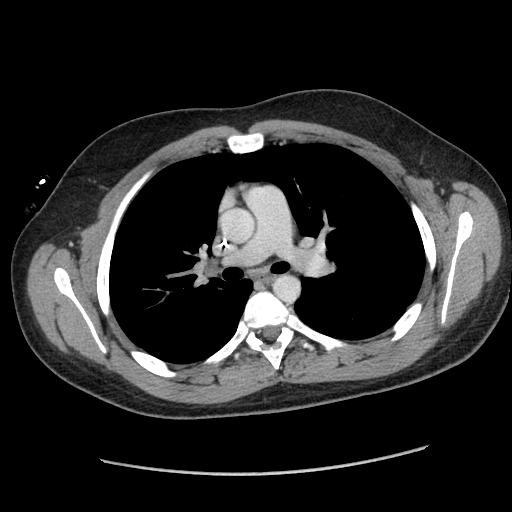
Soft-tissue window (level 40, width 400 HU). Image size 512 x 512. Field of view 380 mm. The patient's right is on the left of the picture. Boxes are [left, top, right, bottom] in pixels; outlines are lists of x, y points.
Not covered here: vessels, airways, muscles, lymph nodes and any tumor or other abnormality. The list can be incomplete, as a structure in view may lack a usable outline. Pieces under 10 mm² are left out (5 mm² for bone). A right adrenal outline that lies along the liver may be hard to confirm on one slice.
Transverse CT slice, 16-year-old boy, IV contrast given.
Anatomy:
[{"structure": "right lung", "location": ["outline 223,153 237,157 230,167 228,181 217,204 211,243 201,244 194,253 186,246 181,251 187,256 194,256 196,261 188,269 164,275 167,280 192,275 191,286 197,288 213,278 222,280 222,273 227,268 238,268 242,273 240,279 251,282 251,291 234,333 216,351 188,363 166,361 137,345 114,314 110,301 110,262 116,234 134,199 160,171 177,162 with a hole 142,287 160,287 174,292 162,304 145,310 163,293 141,292"]},
{"structure": "left lung", "location": ["outline 300,144 339,146 368,162 394,186 417,227 424,260 419,288 397,319 374,335 360,339 327,335 305,323 294,308 302,295 304,278 321,278 340,268 327,255 326,240 337,226 328,221 326,208 321,208 321,227 317,234 305,235 292,214 286,194 274,182 266,179 251,181 242,177 236,181 229,179 243,154 271,146 with a hole 294,178 300,186 303,199 293,183"]},
{"structure": "spinal canal", "location": ["outline 267,326 278,327 279,332 275,338 267,339 264,336 262,331"]},
{"structure": "esophagus", "location": ["[262, 274, 274, 285]"]},
{"structure": "skeleton", "location": ["outline 57,268 65,270 68,275 73,294 92,323 98,339 105,348 104,352 100,349 87,322 78,307 68,296 63,294 58,289 54,280 54,272", "outline 145,175 147,175 147,177 135,191 121,213 113,234 113,243 109,257 107,276 108,305 107,311 104,312 100,306 97,294 97,274 100,256 120,204 131,189", "outline 133,352 145,353 158,359 164,364 168,371 173,373 173,375 161,376 151,372 142,366 134,358 132,355", "outline 242,321 248,330 247,333 232,351 218,360 208,361 208,359 211,356 219,351 232,339 237,332 240,322", "outline 251,134 261,135 262,144 260,147 251,151 244,152 235,152 232,150 228,142 230,137 245,136", "outline 260,292 270,293 285,307 288,312 284,317 284,321 277,324 266,324 260,327 253,327 249,325 255,322 255,318 253,316 247,319 244,318 246,306 249,300", "[246, 332, 261, 350]", "outline 284,327 288,328 293,333 291,335 289,342 283,349 283,353 279,361 278,367 275,368 263,352 264,350 270,349 276,350 282,346 281,342 277,339 282,332 282,328", "outline 290,315 294,316 303,325 314,332 332,338 336,340 339,344 328,348 321,342 308,337 297,329 288,325 287,321", "outline 417,304 420,306 420,311 411,327 401,337 393,339 396,334 395,325 397,322 411,307", "outline 414,206 421,212 431,231 435,246 435,263 433,267 431,267 430,265 430,261 424,248 424,243 420,233 420,229 414,217", "outline 464,212 467,212 472,218 472,230 469,236 462,242 456,257 451,291 446,308 445,319 442,321 442,308 446,296 447,280 451,267 452,258 455,252 458,231 458,219 460,215"]},
{"structure": "outer skin contour", "location": ["outline 317,89 356,92 392,106 466,152 498,185 510,219 510,294 496,325 480,347 467,359 445,371 380,393 289,411 206,419 166,419 134,413 74,387 51,371 24,337 14,305 10,270 14,247 26,224 28,211 45,200 75,158 108,130 149,114 186,108 233,108 290,92"]}]